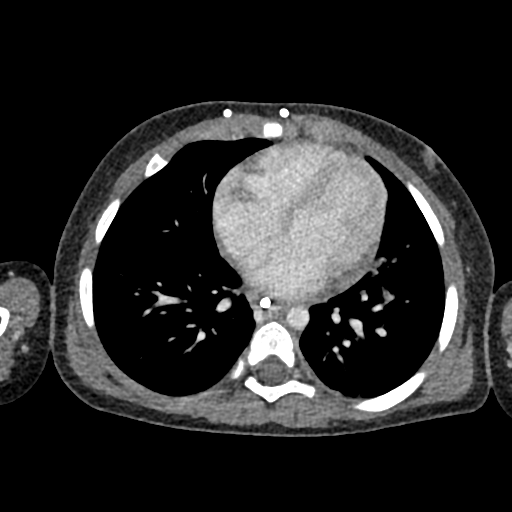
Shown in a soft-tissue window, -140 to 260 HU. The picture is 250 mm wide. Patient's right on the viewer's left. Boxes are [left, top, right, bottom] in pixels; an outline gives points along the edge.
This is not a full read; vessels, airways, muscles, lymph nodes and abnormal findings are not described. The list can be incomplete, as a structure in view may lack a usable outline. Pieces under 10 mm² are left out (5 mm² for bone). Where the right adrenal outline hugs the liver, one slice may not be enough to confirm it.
Pediatric CT, axial slice, 3-year-old male, contrast given.
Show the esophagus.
At [249, 289, 287, 315].
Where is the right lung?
Outline 247,138 264,140 267,144 231,166 218,181 211,198 211,232 217,253 239,278 234,287 220,287 228,294 215,304 214,311 218,314 226,312 232,308 236,298 243,297 251,311 251,335 231,366 208,387 183,395 161,393 121,369 100,338 94,317 93,291 100,247 129,196 184,147 207,140 235,142 with a hole 151,289 185,297 188,303 155,308 142,318 141,313 156,299 149,291 with a hole 189,321 201,327 206,338 190,353 184,354 182,352 193,342 197,332 196,328 184,327.
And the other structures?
- Heart: outline 289,141 319,142 350,152 371,167 385,192 378,243 369,267 347,287 319,299 294,299 253,283 227,260 214,232 214,197 224,177 248,157
- Spinal canal: [257, 359, 285, 383]
- Left lung: outline 380,166 410,194 435,240 443,272 443,314 429,353 412,375 379,395 347,395 320,379 300,348 300,338 310,322 311,307 326,303 367,274 376,276 386,260 378,252 388,203 388,190 377,169 with a hole 384,289 395,298 381,310 373,312 371,308 382,301 with a hole 336,306 342,317 338,324 334,324 330,317 with a hole 350,317 363,322 363,339 356,338 347,321 with a hole 377,326 383,326 387,331 384,338 374,332
- Bones: [0, 308, 9, 334]; [80, 270, 93, 324]; [96, 202, 118, 239]; [146, 156, 165, 175]; [234, 363, 242, 377]; outline 250,378 254,379 262,386 269,387 279,386 293,380 311,387 313,389 313,393 312,395 308,396 300,392 291,391 270,401 248,387 246,382; [248, 322, 293, 365]; [264, 124, 281, 136]; outline 420,373 423,375 423,378 417,387 410,394 394,405 380,411 369,411 359,407 361,403 389,392; outline 411,186 421,194 437,218 443,234 443,240 440,243 436,239 426,218 416,202 410,190; [440, 287, 457, 348]
- Skin surface: outline 216,100 311,102 357,110 418,138 445,163 469,197 483,225 497,272 511,283 510,413 489,403 459,415 323,437 208,433 164,427 102,411 85,403 53,373 42,375 16,399 1,403 1,262 49,263 82,189 100,161 125,134 167,110